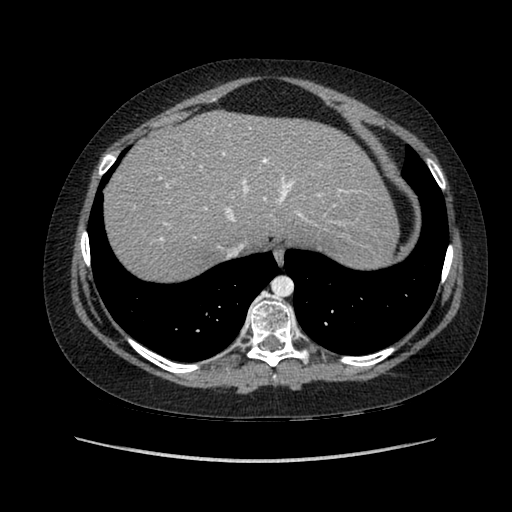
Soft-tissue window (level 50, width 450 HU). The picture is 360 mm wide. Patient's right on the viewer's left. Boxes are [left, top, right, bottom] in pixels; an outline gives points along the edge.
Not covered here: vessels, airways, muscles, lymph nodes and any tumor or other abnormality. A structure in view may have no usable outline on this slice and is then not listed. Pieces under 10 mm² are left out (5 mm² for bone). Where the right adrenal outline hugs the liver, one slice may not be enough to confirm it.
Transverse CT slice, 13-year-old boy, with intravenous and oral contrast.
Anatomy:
[{"structure": "right lung", "location": ["outline 100,189 103,229 109,247 122,267 142,282 181,284 230,260 266,252 271,254 277,265 276,273 253,298 238,332 220,351 196,361 173,359 133,337 112,316 94,280 88,235 90,212", "[101, 173, 109, 184]"], "area": "about 63.4 cm² on this slice"},
{"structure": "liver", "location": ["outline 216,110 310,120 342,132 355,141 377,170 397,216 399,236 386,263 371,267 366,257 331,256 314,248 276,243 264,251 219,261 178,281 146,280 127,269 116,255 106,230 103,200 107,182 151,137 190,118"], "area": "about 184.7 cm² on this slice"},
{"structure": "spinal canal", "location": ["[262, 334, 283, 352]"]},
{"structure": "esophagus", "location": ["[274, 245, 283, 265]"]},
{"structure": "left lung", "location": ["outline 408,147 427,167 445,204 447,246 437,288 421,318 392,343 368,353 337,353 315,341 298,321 294,309 294,280 286,271 284,256 288,250 313,252 355,272 376,272 402,263 416,247 422,232 419,196 402,174"], "area": "about 69.6 cm² on this slice"},
{"structure": "skeleton", "location": ["[80, 233, 89, 263]", "[99, 155, 114, 174]", "outline 132,341 171,362 184,365 194,365 195,369 192,371 182,373 175,373 169,371 157,365 139,353 132,346", "outline 271,300 279,302 291,310 293,317 291,346 297,352 305,352 307,355 305,359 299,357 284,357 276,364 270,365 262,359 248,355 253,348 275,352 282,350 286,345 284,341 274,334 274,330 271,330 260,341 256,343 252,341 254,333 248,321 250,311 256,303", "outline 386,349 390,349 390,353 371,365 358,366 345,363 343,361 344,358 349,356 367,356 371,354 376,354", "[429, 162, 444, 187]", "outline 449,247 452,249 453,254 447,275 445,278 443,278 442,270 444,266 446,252"]},
{"structure": "outer skin contour", "location": ["outline 234,58 327,62 389,82 411,95 427,110 463,164 475,190 485,227 485,305 481,325 469,353 453,373 429,391 386,409 340,417 278,419 267,416 248,421 203,419 122,401 85,378 60,349 44,300 44,249 56,201 72,166 100,127 136,94 190,68"]}]